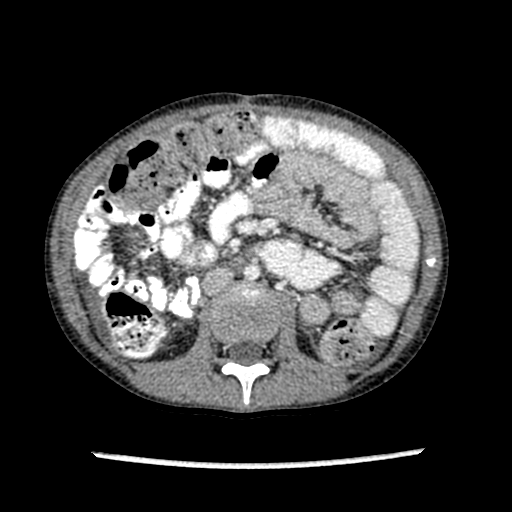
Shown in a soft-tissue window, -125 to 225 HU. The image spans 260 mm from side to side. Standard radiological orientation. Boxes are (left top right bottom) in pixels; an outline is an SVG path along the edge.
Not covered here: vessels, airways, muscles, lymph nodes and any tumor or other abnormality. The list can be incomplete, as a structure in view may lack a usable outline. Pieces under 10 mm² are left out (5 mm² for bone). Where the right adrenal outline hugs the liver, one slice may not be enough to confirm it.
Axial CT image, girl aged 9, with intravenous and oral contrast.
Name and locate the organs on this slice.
Spinal canal: outline M246 340L255 343L261 350L259 358L247 364L235 361L232 359L229 353V349L234 343Z
Small intestine: outline M263 115L286 116L328 125L360 138L382 158L385 176L396 184L407 200L419 228L420 252L413 272V291L409 299L397 308L399 320L389 335H374L353 313L332 314L315 325L304 323L299 313L304 292L270 273L256 249L265 240L287 239L315 250L336 261L343 270L320 285L317 293L330 300L339 287L361 299L370 291V275L380 259L381 249L375 237L367 247L343 249L278 217L251 215L232 227L229 237L216 249L215 258L198 270L180 265L160 252L145 261L141 255L146 240L143 228L133 223L111 227L108 233L111 251L118 264L130 275H156L172 287L180 286L191 275L198 277L200 292L192 319L162 311L124 287H112L98 295L79 268L74 256L75 227L96 187L101 186L119 208L151 213L162 206L207 157L232 155L260 140Z with a hole M237 166L246 168L248 182L222 198L211 211L208 217L211 239L196 238L189 216L200 190L205 185L222 190Z
Large intestine: outline M113 289L122 290L137 298L163 318L166 326L165 337L157 350L149 357L144 359L125 357L115 350L109 326L101 312L105 295Z; outline M234 108L254 111L260 127L257 136L238 150L205 156L152 210L123 207L111 197L105 186L106 176L115 160L133 142L175 122H202L217 112Z; outline M343 316L357 318L370 333L376 344V349L371 357L360 365H333L326 362L320 354L319 342L324 330L333 320Z
Bones: outline M229 362L247 367L257 363H262L269 369L267 373L256 376L252 381L248 398L249 401L247 403L244 402L243 387L238 377L232 373L225 374L222 371L223 366Z
Skin surface: outline M212 92L290 94L349 110L396 139L417 161L431 183L441 207L448 241V272L443 299L433 326L417 353L397 374L372 391L343 403L308 409L232 413L173 407L140 398L117 385L90 364L62 331L48 296L44 243L52 206L65 180L98 146L138 118L170 102Z